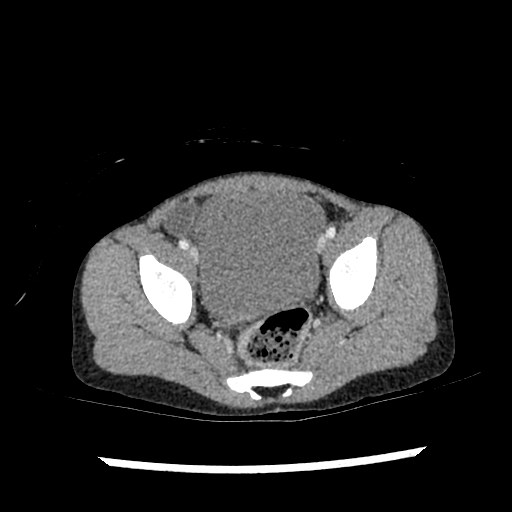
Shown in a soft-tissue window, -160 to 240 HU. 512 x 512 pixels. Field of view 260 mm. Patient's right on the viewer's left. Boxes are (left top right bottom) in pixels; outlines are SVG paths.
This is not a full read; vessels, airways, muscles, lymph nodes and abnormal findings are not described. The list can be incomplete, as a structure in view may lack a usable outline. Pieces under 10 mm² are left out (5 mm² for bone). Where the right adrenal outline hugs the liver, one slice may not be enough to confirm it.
Axial CT image, girl, 5 years old, contrast-enhanced.
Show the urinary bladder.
Outline M284 190L311 198L323 211L325 223L315 244L317 287L307 298L295 303L266 311H244L226 318L216 316L207 307L201 286L198 224L204 204L218 195Z.
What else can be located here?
- Small intestine: (162 199 199 240)
- Large intestine: (260 305 311 334)
- Rectum: (237 324 300 369)
- Uterus and cervix: (230 314 256 323)
- Bones: (139 254 192 324); outline M264 369L282 370L289 372H310L312 375L309 381L301 386L288 382L278 385H252L250 389L260 397L259 399H254L248 391L238 392L232 389L227 383V380L229 378L242 376L250 372Z; outline M366 237L373 238L376 243V274L371 291L363 303L357 307L353 309L342 308L334 299L331 291L329 272L341 254L355 247Z
- Skin surface: outline M245 170L275 171L307 178L354 198L399 210L422 226L439 254L451 308L454 348L451 361L441 374L411 388L342 407L248 417L212 416L148 403L96 389L78 376L72 361V297L78 270L89 250L109 232L179 190L206 178Z